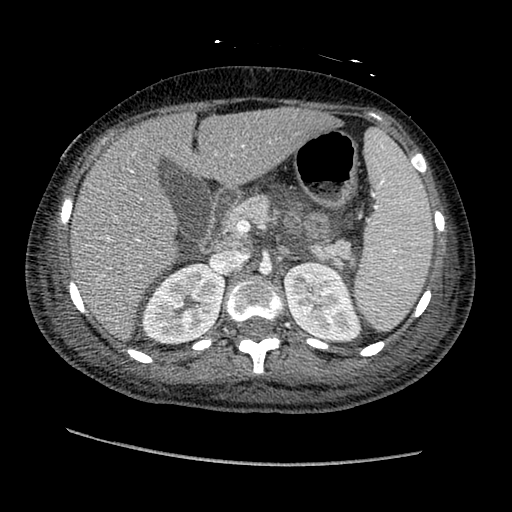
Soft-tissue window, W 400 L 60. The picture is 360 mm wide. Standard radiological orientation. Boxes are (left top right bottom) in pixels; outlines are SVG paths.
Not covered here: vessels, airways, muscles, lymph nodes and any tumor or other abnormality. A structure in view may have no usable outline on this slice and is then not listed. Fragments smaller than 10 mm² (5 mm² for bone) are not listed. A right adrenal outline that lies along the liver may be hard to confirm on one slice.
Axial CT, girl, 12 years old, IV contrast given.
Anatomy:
Spinal canal: outline M253 316H258L265 319L270 325L269 333L258 341L245 337L241 332L242 324L248 318Z
Liver: outline M284 107L322 111L341 120V124L314 133L274 168L242 184L207 177L170 154L165 153L158 158L156 178L176 217L179 259L159 271L144 289L137 309L133 340L126 342L112 335L86 302L76 279L70 251L76 201L93 164L126 132L159 116L194 111L199 119L213 114Z
Gallbladder: outline M161 156L175 160L201 178L209 190L211 210L198 243L191 242L185 236L174 208L162 190L158 174V164Z
Spleen: outline M369 126L386 134L410 161L424 186L433 222L432 255L421 292L405 318L387 332H379L369 325L353 292L362 256L364 225L373 209L363 148L364 133Z
Stomach: outline M331 130H340L350 136L356 148L353 188L347 197L336 203L322 202L308 195L298 183L294 164L295 153L304 143Z
Pancreas: outline M256 195H263L266 198L269 206L268 209L258 215L243 217L234 223L231 222L230 216L233 211L244 201Z; outline M335 239H346L350 244L353 256V261L349 265L342 266L338 269L317 258L312 251L311 245L312 243L325 244Z
Duodenum: outline M226 185L237 187L239 189V196L229 214L228 222L219 246L214 250L206 252L202 249V243L212 217L215 194L221 187Z
Small intestine: outline M312 212H322L327 215L329 219L330 231L324 238L320 240L311 239L304 231V218Z
Right kidney: outline M198 263L208 265L224 279L221 305L214 323L201 335L181 343H163L147 336L142 329V319L153 291L180 268Z
Left kidney: outline M305 263L324 264L341 277L359 320L360 328L355 336L345 340L325 339L310 333L295 320L286 301L284 279L291 268Z
Bones: (61 199 71 222); outline M70 283H73L79 292L84 308L83 311L77 308L71 298Z; outline M129 349H134L136 351L144 353L151 358V361L144 363L133 358L128 353Z; (193 339 210 350); outline M231 295L234 296L235 302L233 308L240 315L250 307L258 306L270 310V302L274 296L280 299V305L272 312L273 315L270 318L253 315L240 321L234 319L227 310V302L231 298Z; outline M268 337L272 339L275 338L278 340V346L273 349H269L265 352L263 359V369L260 373H256L254 371L252 357L249 353L240 350V342L243 339H249L256 343H259L263 339Z; (307 338 327 348); outline M377 342H382L384 344L378 352L372 355L361 354L360 352L364 348Z; (411 154 425 171); outline M427 291L430 293V299L428 304L425 309L417 316L415 314L417 305L421 297Z; (435 212 444 230)
Skin surface: outline M220 66L310 70L367 88L403 111L427 135L443 158L461 198L471 233L475 258L473 298L465 323L449 350L431 370L407 387L362 405L325 413H230L149 403L117 393L86 376L66 362L40 331L26 291V248L40 200L68 145L99 117L139 90L170 76Z